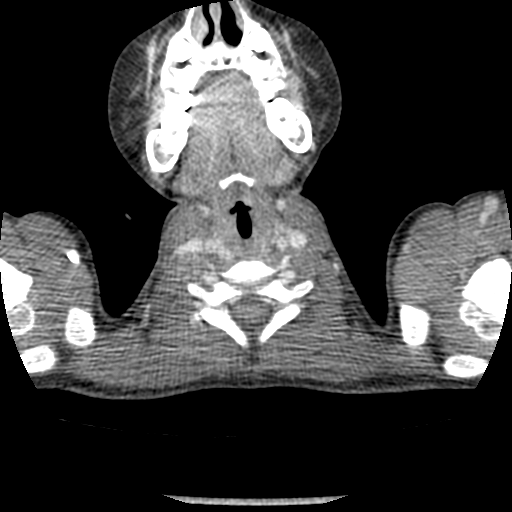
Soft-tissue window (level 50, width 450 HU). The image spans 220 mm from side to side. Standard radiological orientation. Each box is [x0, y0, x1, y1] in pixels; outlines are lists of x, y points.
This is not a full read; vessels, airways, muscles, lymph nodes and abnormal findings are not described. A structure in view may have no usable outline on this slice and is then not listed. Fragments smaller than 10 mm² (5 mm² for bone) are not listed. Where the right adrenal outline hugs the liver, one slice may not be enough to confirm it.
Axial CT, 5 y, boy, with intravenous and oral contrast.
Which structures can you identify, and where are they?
Vertebral canal at outline 243,294 262,294 272,300 274,305 273,310 270,316 263,323 253,326 245,326 237,323 232,318 230,313 230,304 235,297. The esophagus is at [234, 240, 265, 259]. Bone at outline 1,259 22,273 30,276 32,279 29,291 27,292 26,298 23,302 25,304 29,304 35,313 36,326 21,334 13,334 8,317 4,297 5,293 3,291 3,273 1,271 0,264; outline 40,346 47,346 53,352 55,360 48,369 33,372 27,369 25,361 21,354 25,350 29,350; outline 72,308 83,310 89,314 94,331 94,337 91,343 80,346 66,339 65,324 67,321 69,310; outline 240,7 250,20 267,32 286,68 286,75 280,79 283,86 274,91 267,101 284,98 299,109 309,121 313,144 304,152 292,151 268,128 265,111 257,90 251,84 251,77 240,69 212,69 201,75 193,89 188,91 200,98 196,105 184,110 193,112 193,120 186,130 187,139 176,161 165,172 152,171 146,155 146,139 150,129 161,126 159,122 154,125 150,122 156,109 164,105 160,72 169,40 184,27 188,13 194,9 190,20 191,34 195,36 202,19 206,30 201,31 203,36 197,42 203,48 217,41 235,48 244,33; outline 217,282 223,282 230,286 235,286 234,289 239,290 241,292 240,295 228,298 217,305 212,305 203,298 191,294 188,289 188,284 195,284 206,292 211,292 214,289 213,284; outline 202,308 222,311 226,310 229,319 243,333 245,337 245,343 238,343 224,330 212,325 200,315 197,316 199,319 195,319 193,315; [219, 173, 254, 188]; outline 251,260 260,260 274,271 268,275 254,280 253,282 233,281 222,274 238,262; outline 284,279 286,282 282,285 289,290 307,281 310,281 312,286 304,294 293,297 285,303 257,292 263,286 266,286 274,280; [261, 305, 299, 341]; outline 403,305 409,305 423,310 429,318 427,321 427,330 425,333 426,336 424,340 414,347 409,345 403,338 403,331 401,327 401,310; outline 457,355 469,355 476,358 480,358 485,361 486,365 481,372 474,375 453,375 447,372 444,367 444,364 450,357; outline 498,258 505,260 510,267 507,302 502,321 496,328 498,335 495,339 485,341 477,334 472,325 463,322 458,310 466,300 461,294 464,290 462,286 468,283 474,272 483,264. Body surface (skin): outline 230,0 264,1 313,31 331,57 340,87 340,115 333,135 310,174 307,188 353,284 369,305 377,307 383,300 390,241 410,213 428,204 455,200 481,191 497,194 509,206 510,308 487,364 473,383 453,389 377,394 281,387 209,389 154,399 116,400 51,389 39,384 29,373 1,307 1,220 26,213 48,212 71,222 89,245 103,298 114,308 126,305 142,286 154,262 165,205 129,165 112,136 107,101 114,66 126,46 151,26 179,12 218,1 223,1 221,30 224,38 236,44 241,32 236,28 233,13 226,2.